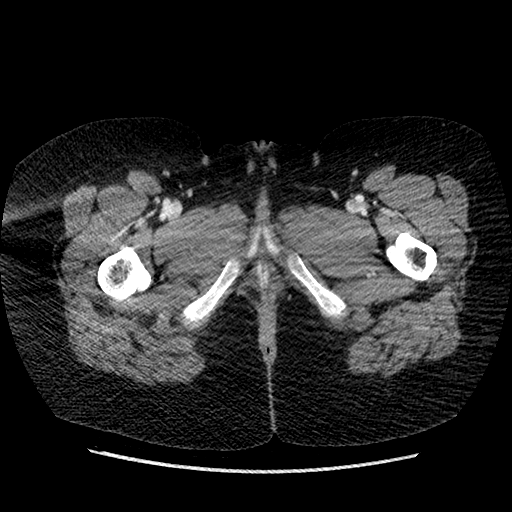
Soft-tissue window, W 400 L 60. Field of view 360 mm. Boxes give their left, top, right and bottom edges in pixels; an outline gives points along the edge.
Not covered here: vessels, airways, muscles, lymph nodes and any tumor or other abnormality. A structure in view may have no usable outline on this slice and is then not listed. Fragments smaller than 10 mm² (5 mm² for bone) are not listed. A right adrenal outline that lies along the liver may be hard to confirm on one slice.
Pediatric CT, axial slice, boy, 13 years old, with intravenous and oral contrast.
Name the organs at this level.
Right proximal femur and left proximal femur.
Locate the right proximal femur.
At left=98, top=247, right=150, bottom=300; 9.3 cm².
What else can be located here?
- Left proximal femur: left=388, top=233, right=435, bottom=279; 7.4 cm²
- Other bones: outline (228, 262) (231, 262) (237, 269) (236, 275) (231, 281) (231, 284) (205, 315) (197, 320) (191, 321) (184, 314) (184, 310) (191, 303) (200, 298) (209, 290) (220, 276) (222, 268); outline (298, 258) (303, 262) (307, 263) (310, 269) (309, 272) (319, 284) (335, 294) (343, 302) (345, 307) (341, 311) (341, 313) (330, 314) (327, 312) (319, 304) (316, 298) (303, 282) (293, 276) (290, 272) (290, 268) (298, 260)
- Skin surface: outline (144, 116) (168, 118) (187, 125) (209, 150) (244, 142) (312, 146) (342, 124) (387, 116) (433, 116) (474, 130) (487, 148) (510, 217) (510, 294) (487, 363) (452, 418) (431, 431) (374, 445) (312, 448) (273, 440) (252, 449) (218, 452) (149, 445) (88, 429) (57, 415) (24, 363) (2, 298) (1, 215) (18, 165) (35, 149) (89, 122)